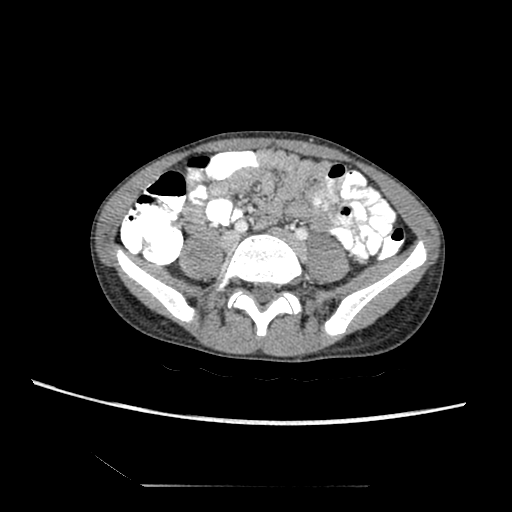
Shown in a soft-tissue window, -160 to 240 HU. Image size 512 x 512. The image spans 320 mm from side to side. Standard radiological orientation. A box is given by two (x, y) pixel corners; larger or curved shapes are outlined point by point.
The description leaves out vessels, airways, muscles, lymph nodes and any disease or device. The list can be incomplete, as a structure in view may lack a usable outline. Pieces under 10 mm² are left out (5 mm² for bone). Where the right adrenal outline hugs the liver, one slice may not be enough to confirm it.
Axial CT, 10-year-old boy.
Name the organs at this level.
Large intestine and small intestine.
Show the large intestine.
Outline (197, 153) (209, 153) (211, 159) (203, 169) (192, 166) (185, 168) (188, 195) (179, 213) (179, 225) (183, 234) (179, 254) (168, 264) (151, 263) (124, 247) (120, 238) (120, 224) (148, 184) (178, 161); outline (400, 223) (404, 226) (406, 233) (403, 243) (399, 250) (389, 257) (378, 260) (377, 257) (383, 239) (386, 238); about 22.1 cm² on this slice.
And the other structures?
- Small intestine: outline (266, 148) (291, 152) (304, 159) (310, 157) (316, 162) (320, 159) (342, 162) (367, 179) (394, 211) (396, 218) (381, 239) (377, 252) (366, 263) (356, 260) (331, 232) (310, 229) (299, 219) (281, 219) (268, 227) (253, 229) (255, 204) (242, 193) (232, 197) (243, 211) (229, 225) (215, 220) (192, 223) (182, 215) (190, 198) (189, 168) (204, 172) (214, 154); about 54.5 cm² on this slice
- Skeleton: outline (118, 250) (120, 250) (146, 273) (178, 292) (187, 305) (193, 310) (192, 318) (188, 321) (177, 318) (151, 292) (130, 277) (119, 264) (117, 257); outline (263, 234) (277, 238) (291, 250) (297, 258) (300, 273) (284, 283) (251, 281) (233, 275) (220, 287) (236, 248) (245, 239); outline (239, 291) (250, 297) (260, 312) (264, 312) (274, 301) (282, 297) (285, 293) (290, 293) (297, 299) (300, 309) (297, 313) (280, 312) (276, 314) (268, 322) (265, 329) (265, 334) (258, 335) (256, 323) (244, 309) (236, 307) (233, 304) (230, 307) (228, 306) (229, 299) (236, 292); outline (420, 241) (423, 244) (426, 255) (422, 264) (410, 270) (378, 292) (352, 318) (345, 331) (335, 335) (331, 335) (326, 331) (325, 323) (336, 312) (347, 296) (379, 281) (398, 269)
- Outer skin contour: outline (242, 130) (300, 132) (339, 144) (392, 175) (431, 211) (444, 240) (441, 282) (428, 315) (404, 342) (384, 353) (365, 357) (293, 363) (236, 359) (151, 337) (129, 324) (114, 309) (100, 286) (90, 249) (92, 223) (102, 202) (126, 177) (159, 156) (208, 136)